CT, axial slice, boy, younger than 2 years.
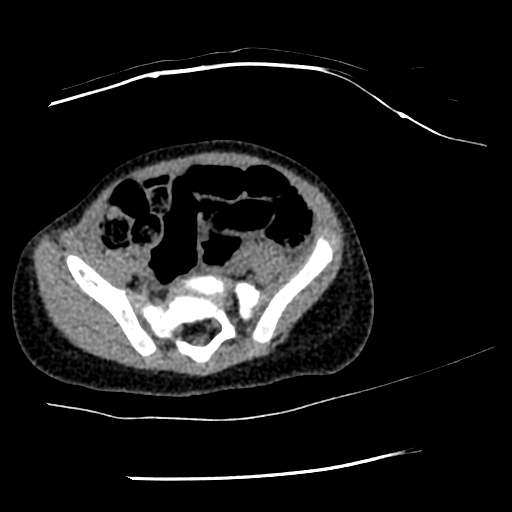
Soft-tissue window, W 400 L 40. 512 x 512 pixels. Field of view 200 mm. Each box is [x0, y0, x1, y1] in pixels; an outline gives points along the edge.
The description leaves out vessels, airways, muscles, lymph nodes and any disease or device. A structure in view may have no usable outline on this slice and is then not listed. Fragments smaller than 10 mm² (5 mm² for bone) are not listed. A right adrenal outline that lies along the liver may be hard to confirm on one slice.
Structures:
Small bowel at outline 196,159 232,163 262,161 279,166 287,174 290,180 271,198 273,212 258,236 247,238 241,231 216,229 212,218 232,203 222,197 195,192 184,174 177,171 167,185 167,207 159,214 160,234 148,247 109,254 92,245 89,225 117,180 131,174 150,176 179,168; area 15.6 cm². The large bowel is at outline 176,174 181,174 197,195 228,202 228,206 211,216 210,225 216,231 239,233 244,236 244,241 226,267 195,270 160,287 150,276 145,257 148,249 163,234 161,216 170,206 169,188; [262, 184, 315, 252]; area 12.8 cm². Bone: outline 70,255 78,257 113,287 125,292 125,296 140,327 155,346 154,351 148,355 142,355 132,345 111,313 80,287 67,265 67,258; outline 182,296 203,298 210,301 224,313 234,329 234,335 223,340 209,358 203,362 198,362 189,355 183,354 178,349 176,343 180,341 192,346 206,346 222,330 221,323 215,317 183,321 171,329 168,336 160,336 154,331 143,313 143,309 147,306 160,308 165,312 171,302; [187, 276, 223, 294]; [236, 283, 259, 317]; outline 320,238 328,243 332,251 331,259 287,303 275,324 270,338 264,342 254,339 254,331 271,300 304,267. The body surface (skin) is at outline 210,140 245,142 295,162 317,176 341,203 359,239 373,288 373,319 361,350 344,367 331,373 189,397 98,391 55,379 39,369 24,352 12,319 12,286 26,245 47,224 131,160 160,148.